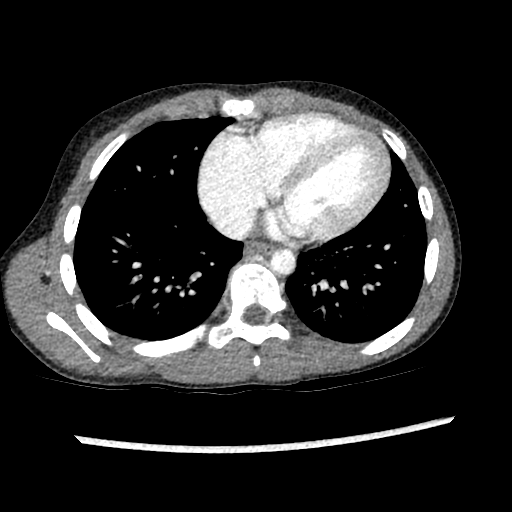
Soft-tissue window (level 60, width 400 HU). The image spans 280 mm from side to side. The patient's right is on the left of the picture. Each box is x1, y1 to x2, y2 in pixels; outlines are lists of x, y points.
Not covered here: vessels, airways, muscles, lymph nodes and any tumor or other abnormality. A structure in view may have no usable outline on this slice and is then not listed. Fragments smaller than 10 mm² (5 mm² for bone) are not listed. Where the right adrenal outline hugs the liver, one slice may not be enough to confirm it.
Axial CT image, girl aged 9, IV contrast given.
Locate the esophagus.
At x1=243 y1=239 x2=275 y2=256.
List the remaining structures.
Right breast: outline [122, 103, 131, 105, 135, 109, 134, 114, 126, 121, 112, 127, 100, 137, 86, 151, 82, 161, 80, 164, 78, 164, 75, 161, 70, 148, 71, 141, 75, 134, 87, 122, 100, 113]
Right lung: outline [213, 117, 231, 121, 211, 138, 201, 154, 195, 174, 195, 195, 205, 221, 225, 238, 239, 242, 241, 256, 227, 270, 223, 290, 213, 308, 189, 329, 154, 339, 113, 329, 92, 310, 76, 276, 74, 249, 84, 205, 104, 167, 137, 134, 160, 122] with a hole [112, 235, 124, 238, 134, 249, 121, 246, 110, 237] with a hole [135, 259, 143, 261, 144, 265, 138, 270, 131, 270, 129, 267] with a hole [196, 269, 202, 272, 202, 276, 193, 284, 198, 292, 194, 296, 179, 298, 174, 290, 166, 296, 162, 294, 166, 284, 184, 283] with a hole [134, 273, 142, 273, 144, 278, 135, 287, 127, 286] with a hole [158, 274, 162, 277, 157, 285, 160, 289, 152, 295, 149, 293, 151, 278] with a hole [142, 290, 144, 292, 133, 311, 130, 304, 115, 307] with a hole [157, 301, 160, 302, 157, 317, 156, 311, 151, 309]
Heart: outline [302, 112, 335, 114, 371, 130, 383, 141, 390, 160, 390, 177, 381, 197, 357, 223, 320, 243, 293, 247, 260, 233, 237, 239, 225, 236, 208, 219, 198, 198, 198, 171, 208, 146, 221, 130, 231, 124]
Spinal canal: x1=240 y1=304 x2=270 y2=326
Left lung: outline [394, 155, 415, 189, 425, 227, 423, 275, 417, 296, 398, 323, 374, 337, 349, 341, 343, 338, 347, 338, 347, 334, 336, 339, 329, 334, 324, 335, 305, 323, 296, 312, 286, 284, 303, 254, 321, 250, 331, 240, 348, 233, 378, 205, 390, 186] with a hole [344, 245, 355, 245, 357, 249, 350, 250, 348, 258, 337, 254, 321, 262, 313, 260, 340, 250] with a hole [321, 277, 326, 277, 338, 291, 335, 294, 319, 292, 313, 298, 309, 285] with a hole [342, 277, 348, 280, 348, 292, 337, 285] with a hole [377, 279, 382, 284, 376, 292, 363, 296, 359, 290, 361, 284] with a hole [321, 303, 326, 305, 325, 321, 319, 310, 312, 311]
Bones: outline [49, 312, 57, 314, 75, 332, 79, 338, 96, 355, 99, 356, 99, 361, 95, 362, 82, 349, 81, 346, 65, 332, 52, 327, 47, 322, 46, 319, 46, 316]; x1=59 y1=254 x2=75 y2=294; x1=63 y1=205 x2=80 y2=242; outline [77, 304, 81, 304, 84, 306, 103, 325, 108, 333, 107, 337, 110, 341, 109, 344, 104, 343, 98, 339, 86, 328, 78, 317, 76, 311]; outline [122, 134, 125, 134, 125, 139, 123, 142, 111, 155, 97, 175, 91, 179, 90, 172, 98, 156, 113, 140]; outline [200, 326, 204, 326, 205, 328, 203, 330, 203, 334, 201, 337, 197, 337, 194, 343, 186, 349, 158, 357, 145, 356, 134, 350, 134, 347, 138, 344, 168, 340, 185, 334]; outline [249, 263, 259, 264, 273, 274, 280, 287, 279, 295, 285, 306, 271, 313, 256, 300, 244, 308, 240, 319, 251, 326, 277, 323, 287, 330, 289, 337, 287, 339, 269, 337, 258, 344, 242, 337, 233, 337, 221, 347, 214, 347, 209, 343, 208, 335, 212, 328, 223, 324, 231, 313, 231, 278, 240, 266]; x1=222 y1=99 x2=254 y2=116; outline [409, 318, 413, 318, 411, 327, 405, 335, 393, 345, 383, 351, 373, 354, 365, 354, 362, 352, 362, 350, 370, 343]; x1=383 y1=130 x2=406 y2=158; x1=418 y1=187 x2=433 y2=218; x1=424 y1=238 x2=438 y2=282
Skin surface: outline [284, 80, 332, 84, 371, 99, 391, 113, 430, 158, 449, 195, 461, 250, 457, 291, 438, 329, 410, 353, 380, 367, 291, 385, 247, 385, 222, 389, 89, 386, 63, 377, 43, 364, 12, 329, 1, 299, 0, 257, 1, 251, 16, 238, 40, 207, 58, 163, 78, 130, 111, 106, 160, 88, 196, 83, 255, 84]